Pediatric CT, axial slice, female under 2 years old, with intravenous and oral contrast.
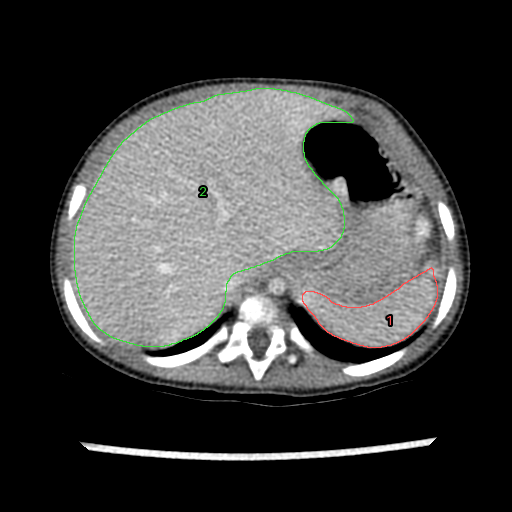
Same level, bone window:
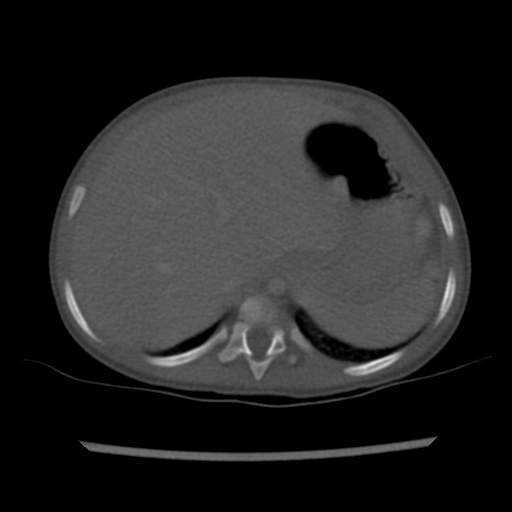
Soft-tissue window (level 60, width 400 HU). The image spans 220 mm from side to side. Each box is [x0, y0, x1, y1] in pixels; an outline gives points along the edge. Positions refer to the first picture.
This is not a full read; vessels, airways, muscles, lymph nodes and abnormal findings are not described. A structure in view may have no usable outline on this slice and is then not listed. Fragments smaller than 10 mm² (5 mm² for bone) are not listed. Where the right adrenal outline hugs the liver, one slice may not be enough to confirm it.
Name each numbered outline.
1: spleen
2: liver
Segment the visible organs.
Liver: outline 255,88 281,89 309,96 346,111 353,119 352,122 317,123 307,131 303,142 308,165 341,204 344,215 341,237 327,249 292,251 234,273 226,284 225,302 218,316 191,337 164,346 142,346 109,336 88,315 78,292 74,270 76,225 104,167 121,142 149,119 217,94
Right lung: outline 214,325 216,327 213,332 205,341 199,345 178,353 164,353 166,350
Vertebral canal: [248, 328, 271, 353]
Left lung: outline 298,310 301,310 322,332 341,342 355,348 362,348 365,350 391,350 384,355 365,361 349,361 331,357 315,347 301,331 294,317
Stomach: outline 327,123 352,123 375,136 405,172 416,204 417,236 409,281 362,305 340,305 329,296 306,289 294,281 319,256 334,248 345,234 348,199 316,176 304,152 306,132 317,124
Spleen: outline 431,267 437,285 437,298 432,310 410,335 391,345 367,347 334,336 318,323 302,301 305,291 314,291 342,306 365,306
Large bowel: [417, 214, 429, 241]
Bone: outline 66,280 70,283 72,287 75,300 82,315 99,341 91,338 78,325 74,319 65,299 64,283; [68, 185, 85, 218]; outline 224,327 227,332 227,337 213,344 205,352 190,362 179,366 163,367 155,365 148,360 149,358 174,356 197,348 207,342; outline 248,298 256,298 258,301 261,301 260,307 263,312 261,316 264,318 253,322 246,333 247,344 252,352 249,357 252,360 260,362 267,357 266,351 273,336 272,330 277,327 284,332 284,350 273,357 259,379 255,378 245,354 240,353 228,361 221,361 218,357 218,354 228,345 234,325 238,322 246,321 241,317 240,305; [291, 327, 308, 348]; outline 400,351 402,352 402,354 392,364 370,374 356,376 344,372 344,369 350,366 364,364; [435, 269, 456, 324]; [438, 203, 454, 238]
Body surface (skin): outline 234,76 323,80 370,92 388,102 405,118 441,167 461,211 467,234 469,287 463,311 449,338 430,359 408,375 379,387 319,397 188,391 139,381 105,365 68,330 56,303 50,277 50,238 62,192 78,160 108,124 139,100 178,84